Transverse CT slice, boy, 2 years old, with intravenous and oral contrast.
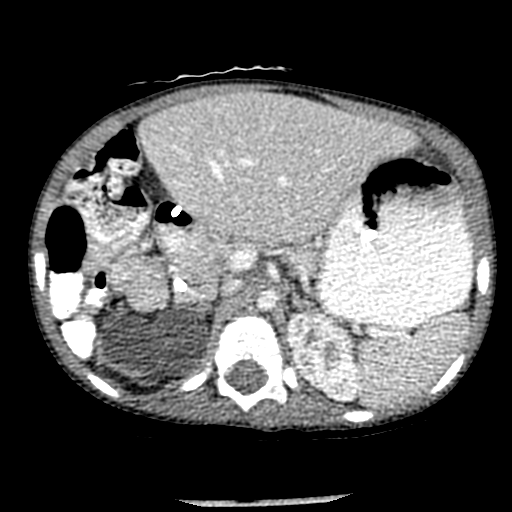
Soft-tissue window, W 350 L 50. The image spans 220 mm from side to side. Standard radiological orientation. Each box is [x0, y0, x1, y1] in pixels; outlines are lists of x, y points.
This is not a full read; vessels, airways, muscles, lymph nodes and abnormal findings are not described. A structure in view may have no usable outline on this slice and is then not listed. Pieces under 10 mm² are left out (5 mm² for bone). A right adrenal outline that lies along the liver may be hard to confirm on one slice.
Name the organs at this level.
Vertebral canal, liver, spleen, stomach, pancreas, duodenum, small bowel, large bowel, left adrenal, right kidney and left kidney.
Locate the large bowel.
Outline 129,122 133,124 143,156 142,170 133,180 142,185 152,203 150,229 153,244 148,251 122,255 103,241 89,238 80,301 95,320 96,331 91,355 85,361 67,345 52,313 43,233 69,175 108,136.
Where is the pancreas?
At [177, 231, 228, 283]; outline 310,247 319,249 313,279 303,266 286,253 293,249.
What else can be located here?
Vertebral canal: [225, 360, 267, 395]
Liver: outline 236,92 269,92 305,98 363,119 400,126 415,133 419,142 410,149 367,164 332,219 319,231 302,239 280,243 233,238 201,222 167,188 140,143 138,127 144,118 158,110
Spleen: outline 453,312 468,314 471,327 456,359 429,389 415,399 391,408 373,409 359,402 363,375 356,348 362,337 400,342 432,320
Stomach: outline 402,154 427,158 449,170 461,183 465,218 475,248 469,300 465,306 442,313 413,329 341,321 326,312 315,295 316,274 324,244 338,212 362,173 380,160
Duodenum: [152, 198, 197, 257]; [171, 274, 207, 304]
Small bowel: outline 92,239 124,257 158,255 167,267 167,307 159,311 141,313 132,309 121,296 116,296 95,315 88,311 82,299 87,285 85,264
Left adrenal: [292, 292, 311, 308]
Right kidney: outline 174,307 199,310 208,323 203,355 187,375 166,378 152,386 137,386 112,373 96,355 96,334 106,321 121,315 155,315
Left kidney: outline 303,309 318,310 342,327 353,341 361,380 357,395 351,401 343,402 328,396 298,370 290,348 288,323 295,312
Bone: [34, 253, 45, 289]; [88, 374, 117, 396]; [182, 367, 211, 390]; outline 247,316 261,318 270,326 278,345 281,370 291,368 297,385 291,387 282,379 281,385 285,390 283,402 265,397 245,410 230,396 220,393 218,386 220,375 215,355 220,346 220,336 225,328 237,318 with a hole 242,358 256,360 267,370 269,376 264,386 253,394 245,396 223,379 226,369; [344, 411, 372, 421]; outline 462,355 462,363 455,375 440,389 435,392 432,392 432,389 451,365; [477, 258, 489, 293]
Body surface (skin): outline 240,75 285,78 415,110 451,130 477,161 489,196 496,238 497,271 491,316 468,369 443,398 424,411 385,425 336,432 264,432 215,425 172,424 129,413 101,401 79,386 50,352 32,306 28,255 38,200 61,155 98,120 141,96 187,81